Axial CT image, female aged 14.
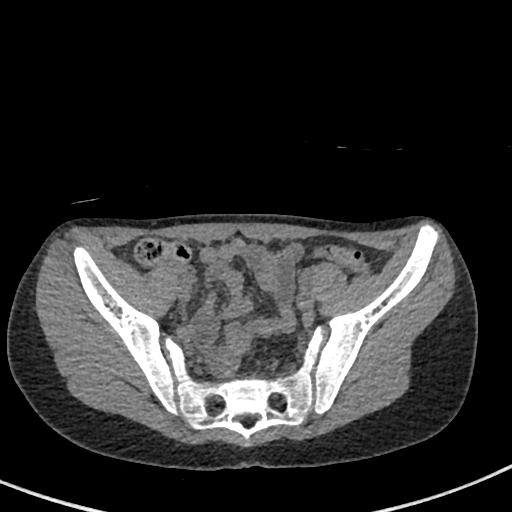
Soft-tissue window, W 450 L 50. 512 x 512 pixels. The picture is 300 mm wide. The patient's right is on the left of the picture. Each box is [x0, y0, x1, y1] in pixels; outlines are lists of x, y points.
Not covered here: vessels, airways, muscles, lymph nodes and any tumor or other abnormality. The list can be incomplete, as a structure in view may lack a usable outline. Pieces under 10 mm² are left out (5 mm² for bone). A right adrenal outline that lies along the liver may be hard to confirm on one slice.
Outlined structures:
Small bowel: outline 237,238 248,244 258,242 280,252 296,241 304,246 304,253 294,267 295,328 283,335 255,337 237,369 227,377 219,377 210,370 196,348 190,333 190,321 211,292 215,293 214,312 217,315 231,297 221,279 206,285 205,269 208,264 200,261 198,255 204,247 217,249 with a hole 237,255 244,258 259,286 276,300 277,312 273,317 253,319 245,325 238,320 227,324 224,327 224,344 215,346 213,343 222,319 233,319 253,309 251,298 242,290 242,273 229,265
Large bowel: [132, 236, 192, 267]; outline 323,243 338,243 359,249 363,253 365,258 364,260 369,264 371,270 366,273 354,273 348,271 337,263 328,259 310,257 310,254 314,248 317,245
Bone: outline 78,247 89,254 106,281 123,300 157,323 159,350 172,380 171,400 175,406 175,413 169,411 162,403 122,338 90,301 74,258 74,252; outline 318,327 322,339 308,372 311,401 299,423 269,425 246,438 222,426 196,428 184,416 178,393 181,382 166,347 168,338 181,350 188,378 195,384 212,384 218,388 237,380 267,382 275,378 292,377 303,367 306,351 with a hole 272,391 281,391 288,397 285,411 275,411 266,406 267,396 with a hole 214,393 225,399 227,407 219,416 211,417 205,413 202,398 with a hole 244,411 262,415 249,430 232,420 233,415; outline 423,226 431,227 437,233 437,238 420,280 372,324 331,405 318,413 316,372 322,350 331,335 330,321 338,315 364,308 394,282 406,265
Body surface (skin): outline 220,212 285,214 345,222 422,216 439,223 465,262 477,306 473,374 465,399 449,423 419,443 372,459 321,467 248,467 215,471 167,469 112,459 85,449 52,429 19,389 6,351 8,319 16,290 47,237 60,225 77,218 163,218